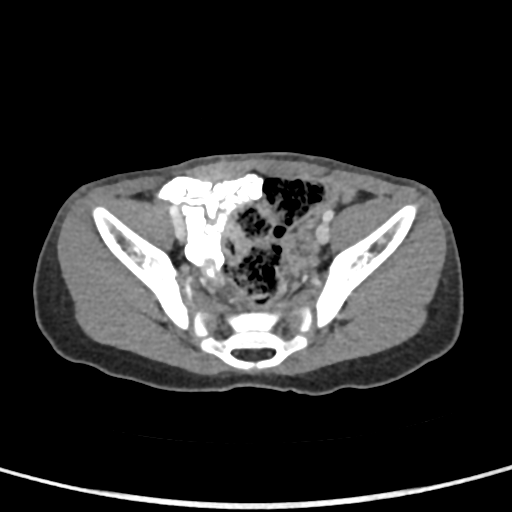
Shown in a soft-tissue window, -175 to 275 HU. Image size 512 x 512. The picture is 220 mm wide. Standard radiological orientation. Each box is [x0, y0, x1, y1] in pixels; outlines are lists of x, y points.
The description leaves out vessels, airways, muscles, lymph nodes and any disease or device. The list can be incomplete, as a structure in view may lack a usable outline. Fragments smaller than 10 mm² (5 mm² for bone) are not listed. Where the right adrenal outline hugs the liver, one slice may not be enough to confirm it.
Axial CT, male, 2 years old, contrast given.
Structures:
The small intestine is at outline 249,172 262,177 261,195 241,203 225,219 219,243 224,260 219,270 226,283 223,288 215,288 186,257 187,223 180,205 156,194 177,176 218,182 235,179. The large intestine is at outline 268,176 320,180 327,184 329,198 283,239 268,239 243,247 235,254 226,255 221,241 228,218 240,206 262,197 263,183; [340, 186, 356, 204]. Rectum: outline 272,240 279,242 283,247 280,295 273,304 266,308 246,306 234,293 232,286 222,273 222,268 229,257 236,256 247,248. Bones at outline 97,207 107,210 169,258 176,272 175,280 182,303 187,310 188,324 185,329 170,318 152,290 107,246 94,219 93,211; [194, 313, 207, 336]; outline 250,313 275,315 277,318 268,331 286,343 296,336 302,336 306,340 305,346 293,351 276,365 261,368 254,365 247,369 230,365 215,354 202,348 201,343 207,338 212,338 221,343 234,335 236,331 229,320 241,314 with a hole 264,346 273,347 276,354 271,359 256,364 238,360 229,352 235,347; [301, 309, 311, 331]; outline 407,205 413,206 415,213 403,239 350,292 337,313 326,324 318,326 316,304 335,257 367,237. Skin surface: outline 248,152 322,156 407,178 426,187 437,199 450,224 461,265 463,318 452,346 441,356 394,381 323,394 261,388 166,390 110,375 72,361 56,351 38,325 33,284 42,245 65,201 82,186 107,176 203,156.